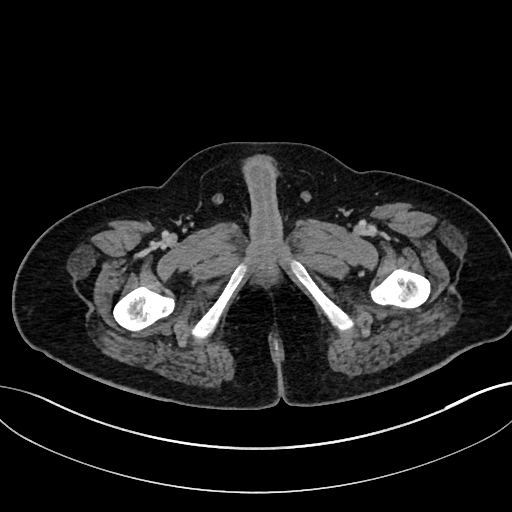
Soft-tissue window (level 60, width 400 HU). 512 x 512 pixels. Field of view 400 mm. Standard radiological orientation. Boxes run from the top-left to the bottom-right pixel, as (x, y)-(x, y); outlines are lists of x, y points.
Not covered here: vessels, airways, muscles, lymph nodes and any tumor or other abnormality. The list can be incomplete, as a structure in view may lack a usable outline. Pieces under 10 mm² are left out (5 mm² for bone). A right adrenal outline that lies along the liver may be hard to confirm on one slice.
Pediatric CT, axial slice, 15-year-old boy, with contrast.
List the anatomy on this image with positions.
Right proximal femur: (114, 288)-(174, 330); about 10.5 cm² on this slice
Left proximal femur: (372, 270)-(429, 307); about 9.8 cm² on this slice
Other bones: outline (239, 266) (242, 266) (239, 271) (241, 278) (226, 302) (213, 327) (206, 335) (202, 337) (195, 335) (192, 331) (199, 321) (217, 301) (228, 284) (232, 274); outline (295, 262) (299, 263) (304, 268) (311, 280) (322, 293) (337, 306) (352, 322) (352, 324) (349, 327) (341, 329) (331, 319) (297, 276) (294, 271) (297, 268)
Outer skin contour: outline (228, 142) (306, 144) (355, 170) (400, 174) (438, 186) (468, 201) (488, 218) (511, 249) (511, 332) (473, 347) (440, 368) (388, 391) (329, 405) (305, 407) (277, 403) (249, 411) (189, 407) (129, 393) (82, 375) (30, 346) (14, 321) (12, 289) (22, 260) (45, 231) (88, 204) (131, 188) (156, 186) (193, 155)